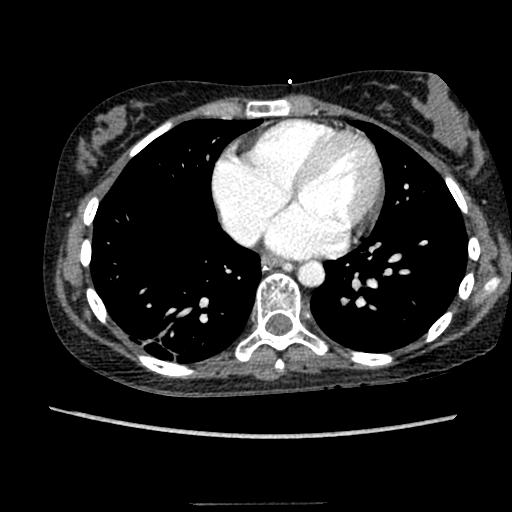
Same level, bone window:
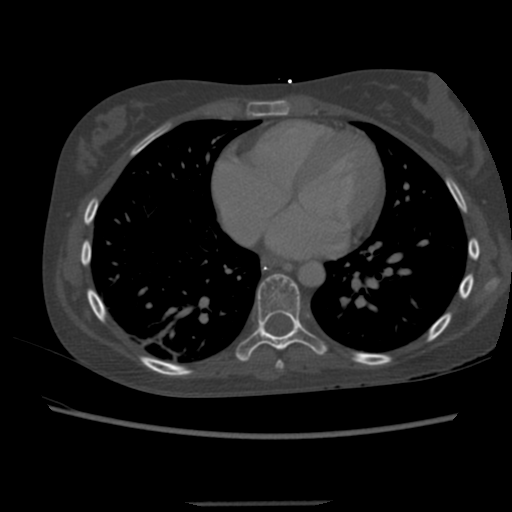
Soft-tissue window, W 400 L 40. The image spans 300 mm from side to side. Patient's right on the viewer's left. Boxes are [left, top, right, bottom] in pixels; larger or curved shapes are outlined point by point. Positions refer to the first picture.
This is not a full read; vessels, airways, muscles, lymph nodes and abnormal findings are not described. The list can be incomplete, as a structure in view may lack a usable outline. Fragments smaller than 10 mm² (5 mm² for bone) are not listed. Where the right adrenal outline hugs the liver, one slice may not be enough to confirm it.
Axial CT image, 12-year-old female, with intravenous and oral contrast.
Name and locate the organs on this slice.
[{"structure": "spinal canal", "location": ["outline 275,314 281,314 291,320 291,328 287,332 282,334 275,334 267,329 267,321 271,316"]},
{"structure": "right lung", "location": ["outline 192,120 257,121 219,152 213,162 209,191 219,227 236,244 257,255 260,276 253,303 236,337 212,355 181,361 180,353 163,342 166,336 171,339 176,334 173,327 176,321 190,314 194,306 188,304 178,308 172,305 167,308 161,319 172,319 150,337 128,333 113,318 97,291 90,263 96,213 128,163 157,138 with a hole 203,295 210,299 206,324 197,319 200,311 197,302", "[147, 344, 170, 359]"]},
{"structure": "left lung", "location": ["outline 357,122 366,122 384,130 437,173 457,206 467,238 465,270 449,304 418,337 387,351 355,349 333,339 319,325 310,306 314,293 326,279 324,264 343,258 368,238 384,205 384,166 375,143 356,126 with a hole 424,238 428,244 418,246 416,244 with a hole 378,240 382,245 368,261 359,252 with a hole 395,251 404,256 390,265 385,260 with a hole 388,265 394,273 382,278 381,272 with a hole 400,267 408,267 412,272 408,276 399,276 396,272 with a hole 355,271 362,279 367,276 379,279 380,286 376,290 354,292 350,280 with a hole 359,294 378,310 357,308 353,300 with a hole 342,295 352,299 344,308 339,303"]},
{"structure": "heart", "location": ["outline 284,118 338,120 364,133 375,150 384,182 382,202 366,236 340,257 289,261 272,255 263,245 247,247 240,244 221,224 212,193 216,162 223,151 243,134 264,123"]},
{"structure": "esophagus", "location": ["[261, 256, 276, 271]"]},
{"structure": "right breast", "location": ["outline 168,81 216,84 219,94 213,101 187,109 148,131 80,198 74,201 60,198 56,192 60,162 68,138 78,122 118,94"]},
{"structure": "left breast", "location": ["outline 364,71 425,72 437,76 454,95 483,139 499,178 498,197 489,204 485,203 440,157 410,135 373,115 328,101 311,92 312,84 320,80"]},
{"structure": "skeleton", "location": ["[80, 240, 91, 265]", "[83, 198, 97, 224]", "outline 89,289 95,292 103,304 105,309 105,316 103,321 101,321 97,317 89,304 87,298 87,291", "outline 168,123 170,125 165,131 152,139 135,154 132,155 130,153 132,149 149,134", "outline 143,356 173,363 191,371 188,374 179,376 162,374 146,366 140,359", "outline 278,273 287,276 297,287 300,323 308,332 317,336 327,349 322,354 317,354 310,347 299,342 290,343 282,349 277,349 268,343 261,343 253,350 248,359 242,361 236,356 236,351 239,345 257,329 258,289 266,278 with a hole 280,312 290,318 293,327 286,334 276,336 267,332 264,329 264,324 270,316", "outline 277,100 284,100 287,103 289,107 287,114 261,115 255,117 248,117 246,115 246,109 250,102 273,102", "[276, 360, 283, 368]", "outline 360,352 369,354 383,354 388,356 390,360 384,364 370,366 357,362 353,359 356,353", "outline 447,313 451,315 449,323 435,338 429,341 428,335 430,328 436,321", "outline 447,178 453,181 461,192 467,207 466,211 463,211 455,200 446,183", "[459, 274, 473, 298]", "[468, 238, 480, 259]", "[486, 278, 497, 290]"]},
{"structure": "outer skin contour", "location": ["outline 360,70 434,72 471,118 496,165 501,191 510,211 510,299 495,342 488,351 448,371 396,383 236,397 175,397 142,391 89,369 68,351 58,338 48,314 42,281 42,254 60,155 76,125 95,106 129,88 164,80 278,85"]}]